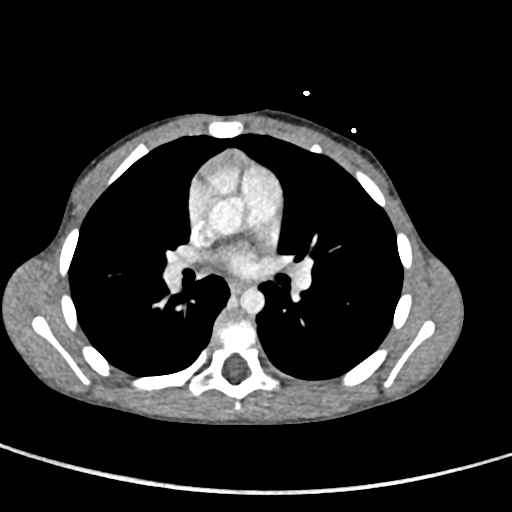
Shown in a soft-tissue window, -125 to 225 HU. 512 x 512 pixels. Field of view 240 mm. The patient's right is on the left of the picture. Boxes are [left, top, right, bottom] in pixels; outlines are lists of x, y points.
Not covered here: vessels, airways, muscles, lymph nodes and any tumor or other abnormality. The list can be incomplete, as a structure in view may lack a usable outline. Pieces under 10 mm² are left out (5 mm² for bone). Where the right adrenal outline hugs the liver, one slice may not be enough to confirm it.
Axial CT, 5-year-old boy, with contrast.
Anatomy:
[{"structure": "right lung", "location": ["outline 248,135 253,138 251,154 228,143 203,161 190,177 187,187 187,240 163,250 165,264 159,276 167,290 159,299 149,303 150,311 156,310 161,314 174,298 172,310 185,321 188,307 196,304 196,299 187,297 185,290 210,276 220,278 229,293 225,304 213,318 207,342 186,367 169,373 141,375 115,365 84,330 72,295 70,268 86,217 131,166 157,148 181,138 206,136 231,141 with a hole 128,270 130,272 124,276 102,281 104,271"]},
{"structure": "heart", "location": ["outline 230,165 256,165 271,172 281,194 278,211 268,221 232,234 214,233 197,227 191,222 189,215 190,189 212,173"]},
{"structure": "thymus", "location": ["outline 229,149 239,150 246,157 253,161 254,164 229,163 219,167 195,183 192,183 196,174 206,162"]},
{"structure": "spinal canal", "location": ["[222, 354, 249, 382]"]},
{"structure": "esophagus", "location": ["[235, 282, 247, 296]"]},
{"structure": "left lung", "location": ["outline 249,134 266,136 327,158 362,188 391,225 401,265 401,286 391,322 367,356 336,375 307,378 287,373 273,362 262,344 257,318 266,306 266,294 261,286 273,283 292,304 299,304 305,297 303,293 314,281 316,259 313,252 320,233 317,229 313,232 302,252 281,251 286,207 284,187 273,169 238,145 238,139"]},
{"structure": "bones", "location": ["outline 38,316 42,317 45,320 52,335 73,360 80,371 88,380 88,383 85,384 79,378 61,353 47,339 40,335 33,328 32,321 34,318", "outline 74,230 77,230 77,241 69,265 66,271 62,274 60,271 61,251 66,238", "[61, 296, 75, 329]", "[83, 346, 108, 375]", "outline 140,144 142,144 146,148 147,152 136,159 115,179 109,182 110,178 115,171", "outline 204,351 205,360 181,385 172,385 148,390 139,388 134,384 136,380 141,378 169,375 185,370 191,366", "outline 243,321 249,324 254,332 254,340 248,348 257,351 257,360 262,372 275,381 275,385 271,389 260,387 254,389 240,398 229,396 216,388 209,388 197,395 194,394 189,387 192,380 210,366 214,352 224,348 219,332 229,325 238,325 with a hole 233,351 238,352 245,358 252,371 252,374 247,379 236,386 228,383 220,373 224,359", "[210, 122, 241, 137]", "outline 379,350 384,350 385,356 381,363 373,372 363,381 353,385 347,385 344,381 346,375 352,369", "[357, 172, 384, 205]", "outline 427,321 431,321 433,323 433,332 416,346 402,364 392,382 388,386 386,386 384,384 392,370 411,345 424,323", "[394, 295, 411, 328]", "[398, 234, 411, 267]"]},
{"structure": "skin surface", "location": ["outline 260,110 282,111 315,122 355,141 380,163 417,233 449,270 461,294 461,330 439,370 423,386 400,399 338,419 289,425 166,425 78,401 46,385 28,367 1,329 1,287 52,239 82,171 110,145 158,120 185,114 239,114"]}]